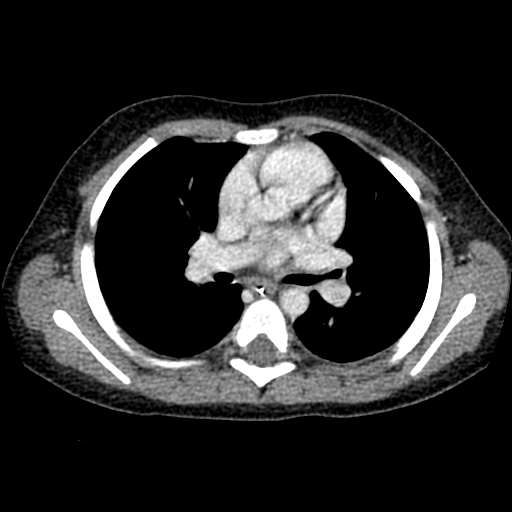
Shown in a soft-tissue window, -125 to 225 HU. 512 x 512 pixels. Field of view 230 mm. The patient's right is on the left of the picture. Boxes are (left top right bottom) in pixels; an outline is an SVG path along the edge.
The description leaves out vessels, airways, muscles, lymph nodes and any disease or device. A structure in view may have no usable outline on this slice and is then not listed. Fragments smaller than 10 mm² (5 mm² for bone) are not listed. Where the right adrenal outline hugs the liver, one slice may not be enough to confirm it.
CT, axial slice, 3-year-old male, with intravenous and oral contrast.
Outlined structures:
Right lung at outline M174 138L195 144L233 143L244 148L219 185L212 229L201 228L186 211L196 237L187 247L182 272L184 279L197 288L207 284L238 286L241 311L217 341L187 355H172L153 349L122 325L102 289L96 251L100 220L118 184L139 160Z. Heart at outline M284 141L310 142L331 161L345 191L342 228L337 239L316 260L303 267L287 271L248 267L237 261L220 241L217 227L220 188L230 169L247 152Z. Spinal canal at outline M260 337L270 340L275 346V357L267 365H258L254 363L247 354V348L249 344L254 339Z. Esophagus at (252 280 274 298). Left lung at outline M332 138L352 144L382 167L404 190L419 215L427 250L425 289L406 326L383 347L348 359H335L314 351L296 327L312 303L320 301L329 314L321 324L326 327L329 337L336 317L352 300L368 292L365 287L356 286L353 277L357 252L347 233L350 188L344 173L325 147Z. The bones are at outline M56 310L64 311L72 319L86 339L107 360L125 375L129 379V382H123L108 369L75 335L70 331L60 327L53 318V314Z; outline M85 246H87L91 251L99 291L107 311L116 328V332L129 348V351L118 344L101 326L88 303L83 287L80 259L81 252Z; outline M149 138L153 139L156 144L139 157L120 177L112 188L98 217L92 225L90 222V214L98 194L120 165Z; (153 360 190 367); outline M233 359H240L249 365H254L259 368L273 367L282 363H290L294 367L288 372L274 377L263 385L259 386L247 375L236 369L230 363Z; outline M264 299L272 302L283 318L287 334L285 351H280L264 332L258 333L244 346L240 345L236 339L247 309L255 302Z; (237 129 276 143); outline M382 158H385L393 162L413 180L419 190V201L416 200L409 193L386 167L381 159Z; outline M429 223L433 224L439 244L441 287L438 303L429 325L416 344L403 356L392 360L398 350L400 340L420 311L428 290L430 277V244L427 225Z; outline M469 293L475 296V303L472 310L446 334V336L421 369L413 375L411 373L412 369L448 324L460 300L466 294Z. Skin surface: outline M320 93L367 98L411 119L449 153L483 200L510 228V303L491 353L478 372L432 398L372 415L230 421L115 411L67 393L27 365L1 302V272L60 169L93 130L116 111L159 96L198 95L260 102Z.